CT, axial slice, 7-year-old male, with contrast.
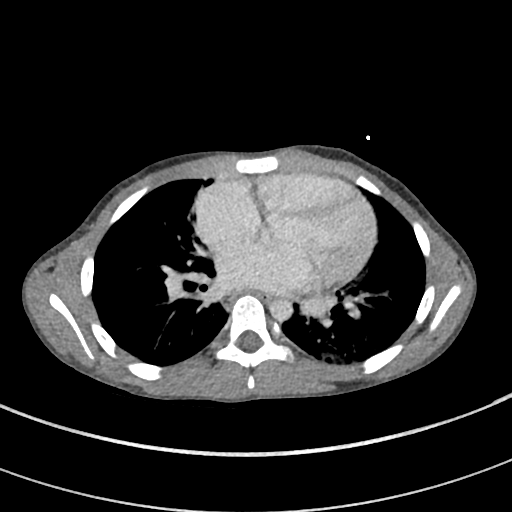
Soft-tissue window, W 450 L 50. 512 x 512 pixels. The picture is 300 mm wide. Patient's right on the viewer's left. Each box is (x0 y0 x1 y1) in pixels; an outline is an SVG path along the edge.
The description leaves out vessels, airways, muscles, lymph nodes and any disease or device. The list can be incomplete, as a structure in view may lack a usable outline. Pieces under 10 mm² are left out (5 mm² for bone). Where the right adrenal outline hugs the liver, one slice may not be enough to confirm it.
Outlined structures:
[{"structure": "spinal canal", "location": ["(238 331 260 352)"]},
{"structure": "right lung", "location": ["outline M177 180L200 182L186 216L192 230L193 250L190 253L210 261L213 274L194 269L182 271L162 263L159 268L165 275V303L197 300L200 302L195 310L197 313L218 304L227 316L217 333L201 349L174 363L158 365L144 361L121 347L104 328L92 298L94 258L110 228L139 200Z", "(184 282 196 291)"], "area": "about 52.5 cm² on this slice"},
{"structure": "left lung", "location": ["outline M369 194L388 203L413 231L425 265V282L419 304L410 323L394 341L361 359L327 350L308 352L284 332L282 326L285 322L297 315L304 318L306 325L313 322L327 330L335 320V308L358 321L362 317L360 306H366V299L375 295L364 289L354 290L368 272L379 243V221Z"], "area": "about 31.3 cm² on this slice"},
{"structure": "heart", "location": ["outline M270 173L329 176L353 186L366 198L374 215L375 238L366 262L350 281L321 293L273 291L234 273L206 246L196 222V206L202 193L226 180Z"], "area": "about 60.3 cm² on this slice"},
{"structure": "esophagus", "location": ["(256 293 271 301)"]},
{"structure": "skeleton", "location": ["outline M51 294H55L71 314L93 358H91L86 353L71 324L49 302V297Z", "(80 258 93 295)", "outline M93 324H97L101 327L112 339L114 343V357L110 355L96 339L92 330Z", "outline M144 188H146L145 192L117 219L111 221L114 212L120 204L131 195Z", "(128 363 160 380)", "outline M244 296H251L261 304L265 318V328L271 341L277 346H282L289 351L284 359L272 358L254 366L251 364L243 366L236 361L221 359L217 356V353L230 342L232 311L236 302Z with a hole M245 329L255 331L264 342L254 353H245L233 344L239 334Z", "(236 157 277 173)", "(248 376 253 388)", "(356 176 379 193)", "outline M397 345H400L402 347L392 359L375 371L369 373L365 372L364 363L368 359L376 354Z", "outline M415 223L420 225L429 241V253L427 255L423 252L416 237L414 230Z", "outline M431 286L434 290V297L431 307L423 320L421 322H418L416 318L418 308L425 292Z", "outline M454 286L459 287V293L445 311L438 324L433 329H431V324L440 305L449 291Z"]},
{"structure": "outer skin contour", "location": ["outline M302 144L346 150L399 180L469 258L476 282L471 310L454 340L435 359L396 379L337 395L237 403L160 400L138 397L84 375L60 360L39 338L22 299L28 271L44 253L72 233L118 183L155 162L181 154L219 150L254 152Z"]}]